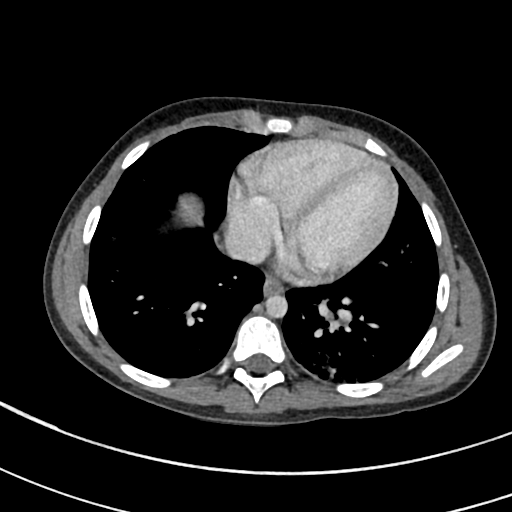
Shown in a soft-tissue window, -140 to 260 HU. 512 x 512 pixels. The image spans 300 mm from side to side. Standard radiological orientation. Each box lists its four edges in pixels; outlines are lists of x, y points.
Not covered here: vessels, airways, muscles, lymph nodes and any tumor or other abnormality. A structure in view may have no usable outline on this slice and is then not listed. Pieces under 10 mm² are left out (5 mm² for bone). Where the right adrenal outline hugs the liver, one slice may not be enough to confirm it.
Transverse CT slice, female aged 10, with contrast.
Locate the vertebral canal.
Outline (254, 354) (263, 354) (270, 359) (271, 368) (267, 373) (255, 374) (248, 369) (247, 360) (250, 356).
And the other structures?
- Right lung: outline (204, 126) (228, 128) (266, 138) (260, 147) (245, 154) (231, 170) (224, 212) (209, 232) (220, 254) (252, 266) (263, 275) (261, 298) (241, 318) (225, 354) (214, 365) (186, 377) (159, 375) (131, 363) (110, 344) (100, 328) (88, 288) (90, 247) (102, 211) (126, 170) (169, 136) with a hole (187, 187) (202, 191) (206, 196) (208, 229) (185, 232) (161, 246) (156, 244) (149, 234) (151, 223) (173, 200) (175, 193) with a hole (200, 296) (208, 305) (203, 312) (197, 313) (204, 321) (197, 321) (188, 328) (181, 313)
- Liver: outline (185, 192) (192, 192) (198, 195) (203, 202) (204, 211) (200, 223) (195, 227) (177, 227) (163, 231) (162, 228) (171, 218) (172, 211) (179, 196)
- Heart: outline (295, 137) (337, 140) (360, 148) (386, 162) (397, 184) (395, 211) (377, 245) (348, 271) (320, 285) (293, 285) (265, 267) (230, 257) (221, 246) (230, 181) (238, 163) (259, 148)
- Esophagus: outline (269, 276) (273, 276) (282, 282) (285, 288) (282, 295) (273, 294) (266, 297) (264, 296) (263, 287) (266, 279)
- Left lung: outline (399, 177) (421, 209) (435, 249) (437, 290) (431, 320) (413, 350) (396, 367) (378, 377) (366, 381) (359, 381) (356, 377) (351, 380) (337, 365) (330, 364) (326, 353) (319, 368) (310, 370) (294, 356) (284, 337) (282, 323) (289, 307) (286, 294) (295, 288) (317, 290) (319, 286) (333, 286) (360, 268) (392, 227) (400, 197) with a hole (402, 242) (409, 242) (410, 246) (401, 254) with a hole (379, 259) (390, 266) (379, 266) (376, 263) with a hole (346, 294) (359, 302) (350, 307) (356, 315) (362, 313) (367, 321) (374, 321) (381, 327) (373, 330) (355, 321) (349, 333) (342, 330) (333, 334) (325, 332) (321, 338) (314, 338) (312, 332) (322, 319) (312, 304) (327, 295) (329, 307) (335, 309)
- Bone: outline (82, 285) (87, 290) (91, 306) (95, 315) (97, 324) (97, 331) (95, 334) (90, 330) (82, 315) (79, 303) (79, 290); outline (96, 206) (99, 206) (100, 208) (99, 218) (91, 238) (88, 242) (85, 243) (83, 240) (84, 226) (90, 212); outline (123, 364) (132, 366) (154, 376) (163, 378) (167, 380) (169, 384) (165, 387) (152, 387) (143, 384) (126, 374) (121, 368); left=122, top=142, right=147, bottom=168; outline (254, 317) (262, 317) (267, 319) (277, 329) (284, 356) (281, 361) (274, 361) (265, 353) (259, 351) (242, 360) (235, 359) (234, 352) (238, 344) (238, 334) (240, 329) (246, 321); outline (237, 368) (243, 369) (249, 376) (253, 378) (262, 378) (275, 371) (281, 372) (284, 378) (282, 381) (277, 382) (265, 389) (261, 393) (259, 399) (256, 401) (250, 389) (241, 381) (234, 377) (234, 373); left=268, top=120, right=291, bottom=131; outline (366, 383) (379, 383) (382, 386) (375, 393) (363, 397) (348, 396) (340, 392) (337, 388) (342, 384); left=365, top=139, right=384, bottom=155; outline (433, 327) (436, 329) (436, 335) (431, 347) (416, 365) (409, 368) (410, 358) (413, 352) (428, 331); outline (423, 204) (425, 204) (431, 210) (440, 229) (441, 242) (438, 245) (432, 236) (426, 218) (424, 216) (422, 207); outline (458, 344) (461, 345) (462, 349) (456, 356) (427, 376) (425, 377) (422, 375) (422, 372) (442, 352); outline (443, 274) (447, 276) (449, 281) (449, 293) (447, 304) (442, 311) (437, 305) (437, 294) (440, 278)
- Body surface (skin): outline (207, 96) (305, 102) (358, 110) (394, 125) (426, 152) (443, 177) (475, 242) (489, 276) (496, 305) (496, 329) (489, 356) (476, 378) (459, 395) (432, 409) (384, 419) (327, 419) (279, 427) (215, 423) (178, 415) (126, 393) (97, 376) (65, 348) (52, 327) (43, 297) (44, 263) (65, 207) (98, 161) (137, 122) (168, 104)